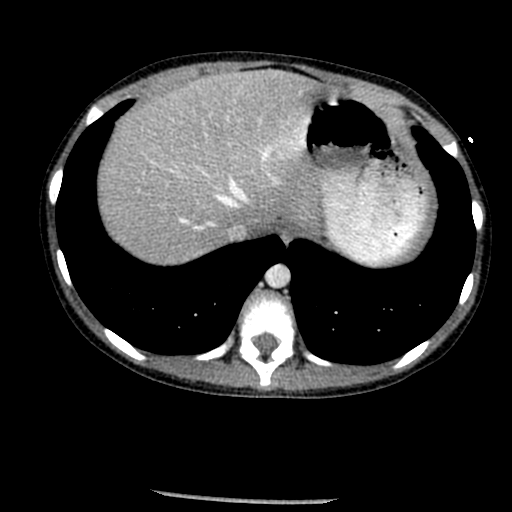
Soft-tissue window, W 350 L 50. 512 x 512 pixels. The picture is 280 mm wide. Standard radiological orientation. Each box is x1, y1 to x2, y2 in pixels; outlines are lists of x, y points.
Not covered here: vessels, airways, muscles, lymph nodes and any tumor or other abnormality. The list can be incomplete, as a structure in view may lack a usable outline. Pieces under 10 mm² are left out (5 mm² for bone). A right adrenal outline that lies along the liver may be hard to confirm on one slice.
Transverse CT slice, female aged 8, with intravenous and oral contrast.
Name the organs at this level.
Right lung, liver, vertebral canal, esophagus, left lung and stomach.
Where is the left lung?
Outline [417, 128, 424, 130, 459, 165, 467, 183, 475, 246, 471, 267, 457, 301, 445, 320, 427, 338, 394, 357, 376, 363, 347, 363, 321, 357, 309, 349, 300, 331, 292, 302, 292, 272, 285, 259, 286, 252, 293, 242, 303, 240, 363, 270, 396, 270, 414, 263, 432, 240, 440, 213, 436, 182, 418, 151, 420, 140, 414, 132]; area 57.9 cm².
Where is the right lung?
Outline [126, 101, 130, 104, 113, 120, 95, 168, 97, 216, 105, 235, 115, 246, 138, 262, 155, 268, 179, 268, 226, 246, 269, 236, 276, 236, 286, 250, 285, 259, 270, 265, 247, 294, 226, 337, 205, 351, 158, 353, 131, 343, 107, 327, 80, 296, 60, 246, 56, 203, 66, 162, 88, 127]; area 61.3 cm².
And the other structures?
Liver: outline [258, 69, 289, 72, 323, 84, 305, 135, 305, 152, 311, 169, 321, 236, 312, 239, 300, 221, 277, 215, 253, 235, 223, 243, 179, 263, 145, 261, 120, 246, 104, 227, 97, 187, 102, 160, 118, 121, 142, 100, 161, 90, 203, 76]; area 100.7 cm²
Vertebral canal: x1=253 y1=334 x2=277 y2=353
Esophagus: x1=280 y1=219 x2=297 y2=241
Stomach: outline [342, 98, 363, 104, 380, 118, 394, 147, 418, 170, 429, 190, 431, 216, 427, 231, 418, 249, 403, 261, 374, 266, 349, 259, 334, 247, 324, 225, 318, 177, 307, 136, 315, 108, 323, 102]; area 44.2 cm²
Bone: x1=49 y1=170 x2=61 y2=201; x1=57 y1=251 x2=69 y2=283; x1=87 y1=107 x2=102 y2=123; outline [106, 330, 111, 331, 127, 342, 139, 354, 143, 356, 143, 358, 137, 359, 132, 357, 114, 345, 106, 335]; outline [230, 336, 232, 338, 232, 344, 224, 353, 209, 359, 199, 358, 200, 356, 219, 348]; outline [262, 303, 268, 305, 279, 303, 282, 306, 283, 313, 289, 317, 290, 326, 293, 330, 291, 340, 292, 353, 272, 371, 269, 378, 270, 382, 266, 385, 260, 383, 260, 376, 256, 369, 242, 356, 240, 351, 242, 345, 242, 327, 246, 320, 251, 319, 248, 316, 253, 313, 252, 311] with a hole [264, 331, 274, 334, 280, 342, 279, 346, 272, 353, 273, 361, 267, 364, 257, 359, 259, 352, 251, 343, 251, 339, 255, 335]; x1=302 y1=348 x2=326 y2=365; x1=395 y1=342 x2=427 y2=367; x1=444 y1=142 x2=456 y2=155; x1=460 y1=275 x2=472 y2=302; x1=472 y1=202 x2=482 y2=228
Body surface (skin): outline [236, 50, 304, 56, 392, 78, 429, 102, 461, 139, 489, 210, 487, 278, 477, 308, 456, 342, 440, 358, 411, 376, 375, 391, 323, 399, 229, 397, 198, 393, 153, 381, 119, 364, 87, 340, 64, 310, 48, 272, 40, 232, 42, 185, 59, 146, 88, 105, 135, 70, 173, 56]